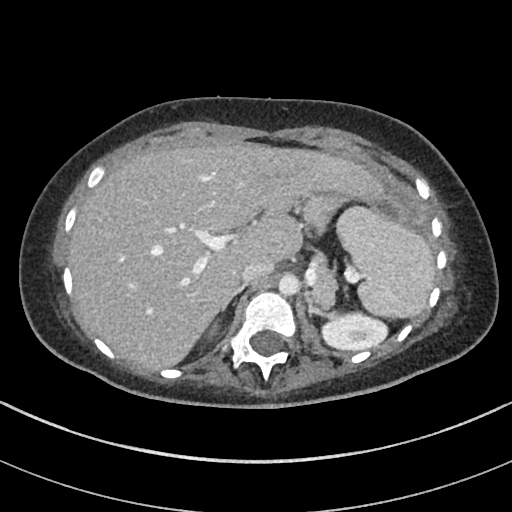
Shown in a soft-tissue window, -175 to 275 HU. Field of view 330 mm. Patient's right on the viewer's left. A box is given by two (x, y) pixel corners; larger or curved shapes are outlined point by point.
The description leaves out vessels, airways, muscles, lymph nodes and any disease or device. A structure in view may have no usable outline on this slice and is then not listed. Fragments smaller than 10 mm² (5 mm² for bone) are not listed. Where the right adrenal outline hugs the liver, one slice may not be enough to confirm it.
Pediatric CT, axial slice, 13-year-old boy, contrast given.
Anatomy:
- Vertebral canal: (250, 330)-(282, 355)
- Liver: outline (196, 147) (328, 154) (360, 166) (383, 186) (383, 190) (351, 193) (315, 189) (298, 197) (285, 213) (301, 229) (299, 248) (277, 261) (255, 261) (246, 265) (241, 272) (241, 280) (183, 357) (167, 367) (146, 367) (109, 345) (84, 321) (74, 298) (71, 238) (86, 202) (115, 171) (147, 154); area 161.5 cm²
- Spleen: outline (356, 206) (413, 232) (428, 246) (434, 259) (434, 277) (425, 304) (417, 314) (408, 317) (380, 316) (362, 304) (358, 287) (364, 276) (336, 229) (342, 213); area 30.7 cm²
- Stomach: outline (315, 193) (333, 193) (348, 198) (348, 200) (337, 209) (329, 221) (324, 232) (320, 235) (305, 219) (301, 209) (301, 205) (304, 199) (309, 195); area 5.0 cm²
- Pancreas: outline (307, 244) (320, 250) (325, 254) (327, 258) (327, 265) (337, 283) (337, 288) (334, 291) (335, 301) (332, 306) (328, 309) (320, 307) (316, 303) (311, 294) (311, 289) (318, 278) (318, 273) (316, 270) (317, 262) (314, 256) (315, 253) (312, 250) (306, 248); area 4.5 cm²
- Right adrenal: outline (243, 283) (247, 284) (232, 297) (226, 308) (222, 312) (221, 309) (224, 304) (232, 293)
- Left adrenal: (305, 297)-(335, 317)
- Right kidney: (207, 325)-(219, 338)
- Left kidney: (322, 313)-(387, 349); area 7.9 cm²
- Bone: (64, 268)-(71, 293); (66, 210)-(75, 230); (88, 168)-(103, 186); (95, 339)-(113, 357); (161, 369)-(180, 378); outline (263, 293) (274, 294) (285, 301) (291, 311) (294, 325) (294, 331) (289, 336) (265, 326) (250, 336) (248, 341) (251, 348) (261, 356) (269, 357) (279, 352) (287, 354) (284, 362) (277, 362) (271, 366) (266, 379) (262, 369) (254, 361) (243, 360) (235, 366) (233, 360) (234, 349) (231, 343) (246, 320) (246, 308) (254, 298); (352, 351)-(369, 362); (398, 326)-(411, 340); (416, 179)-(429, 198); (429, 288)-(439, 305); (432, 219)-(440, 236); (437, 251)-(445, 268)
- Body surface (skin): outline (207, 96) (297, 98) (354, 104) (396, 118) (431, 142) (471, 195) (493, 251) (499, 287) (498, 303) (493, 323) (481, 340) (457, 359) (387, 389) (309, 405) (256, 410) (180, 405) (138, 397) (66, 363) (48, 349) (28, 322) (18, 281) (22, 237) (42, 190) (71, 156) (128, 116) (163, 102)